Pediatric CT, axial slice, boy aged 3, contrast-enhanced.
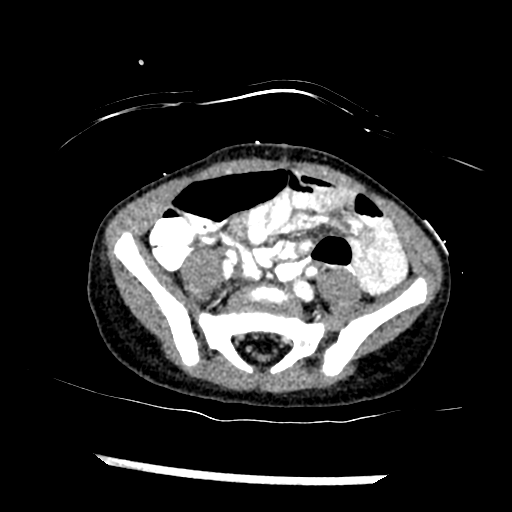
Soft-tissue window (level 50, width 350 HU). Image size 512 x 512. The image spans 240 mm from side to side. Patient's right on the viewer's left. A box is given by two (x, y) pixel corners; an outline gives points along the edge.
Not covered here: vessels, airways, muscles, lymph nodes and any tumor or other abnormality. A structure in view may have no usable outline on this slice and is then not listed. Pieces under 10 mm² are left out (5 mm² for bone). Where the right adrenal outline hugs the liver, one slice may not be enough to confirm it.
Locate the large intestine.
Outline (274, 168) (287, 169) (289, 177) (285, 188) (272, 199) (235, 214) (223, 229) (226, 235) (250, 251) (255, 264) (263, 272) (262, 280) (241, 276) (238, 253) (219, 237) (219, 243) (214, 246) (196, 244) (175, 271) (165, 269) (157, 261) (150, 245) (150, 233) (172, 197) (184, 185) (205, 176); outline (328, 233) (340, 234) (350, 242) (353, 249) (352, 266) (355, 275) (345, 268) (309, 263) (295, 279) (288, 282) (282, 282) (279, 280) (273, 269) (276, 264) (295, 262) (305, 258) (310, 254) (314, 244); about 21.4 cm² on this slice.
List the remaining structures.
Small intestine: outline (290, 167) (361, 192) (386, 212) (408, 264) (408, 274) (402, 283) (378, 296) (362, 290) (358, 286) (353, 263) (354, 246) (338, 231) (320, 236) (305, 256) (274, 263) (267, 269) (257, 264) (249, 248) (226, 233) (225, 228) (232, 218) (275, 199) (287, 188); about 25.4 cm² on this slice
Skeleton: outline (124, 232) (131, 234) (144, 263) (159, 284) (185, 308) (190, 320) (191, 332) (197, 344) (198, 360) (193, 365) (189, 366) (183, 362) (174, 342) (168, 321) (151, 292) (114, 253) (114, 246); outline (202, 313) (212, 316) (244, 313) (278, 319) (297, 318) (305, 324) (321, 323) (324, 331) (312, 353) (275, 373) (270, 370) (291, 351) (293, 348) (291, 339) (275, 331) (261, 328) (233, 334) (230, 342) (239, 357) (252, 369) (248, 372) (235, 366) (217, 349) (210, 347) (198, 321); outline (418, 278) (422, 278) (426, 283) (424, 301) (395, 314) (381, 323) (367, 335) (337, 374) (332, 376) (326, 375) (322, 369) (324, 356) (326, 350) (337, 341) (340, 331) (352, 320) (370, 314) (393, 301)
Outer skin contour: outline (252, 142) (304, 146) (348, 162) (416, 212) (443, 242) (450, 270) (449, 297) (443, 319) (426, 360) (417, 373) (396, 391) (362, 403) (326, 408) (265, 408) (211, 401) (177, 393) (144, 379) (119, 361) (104, 342) (90, 306) (87, 282) (92, 245) (106, 215) (127, 196) (158, 178) (222, 148)